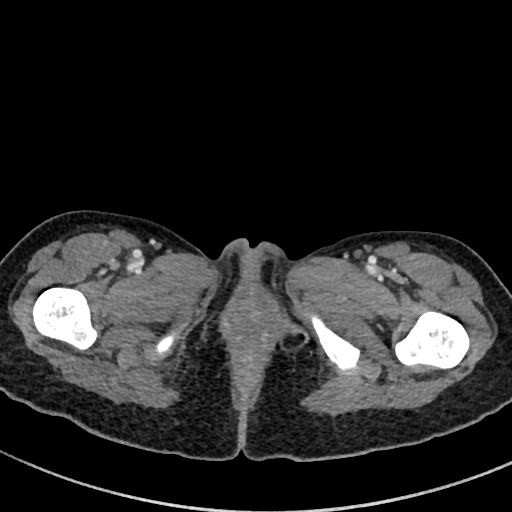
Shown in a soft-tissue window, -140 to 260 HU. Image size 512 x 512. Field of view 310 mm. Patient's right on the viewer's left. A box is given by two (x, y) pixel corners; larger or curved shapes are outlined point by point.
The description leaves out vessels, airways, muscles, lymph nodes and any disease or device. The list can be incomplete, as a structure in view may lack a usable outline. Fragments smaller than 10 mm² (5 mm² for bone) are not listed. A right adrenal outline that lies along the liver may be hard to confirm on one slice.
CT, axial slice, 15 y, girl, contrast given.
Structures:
Upper right femur: outline (51, 288) (75, 290) (84, 296) (91, 328) (96, 333) (93, 342) (88, 347) (80, 348) (64, 339) (45, 335) (36, 327) (33, 318) (34, 306) (40, 295); area 10.2 cm². Rectum: outline (250, 344) (255, 344) (258, 347) (260, 353) (260, 359) (252, 370) (248, 370) (243, 363) (244, 351) (246, 347); area 1.4 cm². Upper left femur: outline (429, 312) (455, 320) (467, 334) (467, 350) (462, 359) (452, 367) (438, 367) (423, 362) (409, 365) (402, 362) (396, 353) (396, 346) (407, 337) (419, 318); area 10.8 cm². The remaining bones are at (157, 336)-(172, 352); outline (314, 317) (317, 318) (326, 328) (359, 351) (359, 355) (354, 367) (342, 369) (334, 361) (330, 359) (323, 348) (319, 336) (314, 327) (312, 321). The body surface (skin) is at outline (77, 210) (112, 212) (155, 222) (209, 254) (220, 251) (233, 241) (246, 240) (267, 242) (290, 255) (301, 256) (350, 236) (384, 230) (416, 230) (454, 238) (473, 250) (510, 288) (510, 406) (464, 429) (423, 443) (325, 461) (248, 457) (220, 461) (189, 459) (109, 441) (64, 419) (37, 411) (0, 390) (0, 259) (40, 223).